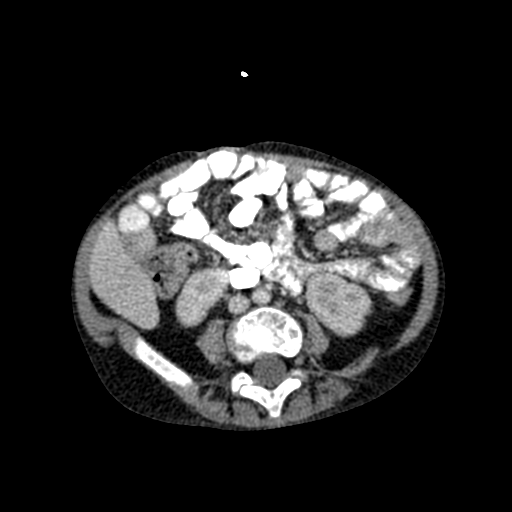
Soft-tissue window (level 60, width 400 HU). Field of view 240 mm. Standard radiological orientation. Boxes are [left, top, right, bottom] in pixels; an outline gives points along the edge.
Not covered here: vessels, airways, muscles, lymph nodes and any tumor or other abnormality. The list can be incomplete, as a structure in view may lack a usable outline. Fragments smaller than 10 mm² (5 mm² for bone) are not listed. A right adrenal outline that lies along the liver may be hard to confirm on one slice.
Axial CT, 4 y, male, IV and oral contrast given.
Anatomy:
[{"structure": "liver", "location": ["outline 110,218 113,218 121,245 147,275 153,286 158,318 151,328 141,327 113,310 99,297 90,283 90,254 102,227"]},
{"structure": "small intestine", "location": ["outline 214,150 288,160 363,181 388,202 409,228 417,244 420,265 400,291 381,290 321,269 308,275 301,293 294,297 284,287 263,276 256,286 236,289 230,283 227,262 220,253 195,239 174,239 175,233 166,233 173,220 166,210 151,223 157,239 163,243 131,255 119,232 118,215 123,205 140,192 156,188 with a hole 211,177 234,180 229,192 240,199 228,211 227,220 235,228 246,228 254,221 263,206 260,194 274,199 278,216 269,242 260,240 238,244 222,237 211,227 203,212 195,206 201,188 with a hole 335,203 355,207 357,211 348,218 316,230 311,238 313,246 328,254 354,239 364,245 377,246 380,252 376,256 351,256 313,263 298,256 295,220 300,217 312,223 323,217"]},
{"structure": "large intestine", "location": ["outline 180,240 184,240 194,246 197,251 197,261 173,296 165,300 157,296 152,280 134,258 138,254 151,251 162,244 172,244", "[387, 286, 413, 307]"]},
{"structure": "right kidney", "location": ["[177, 268, 228, 327]"]},
{"structure": "left kidney", "location": ["outline 320,272 338,276 348,283 356,284 366,292 370,300 371,313 364,316 365,321 362,327 355,333 349,336 340,335 324,325 310,309 306,298 306,286 310,277"]},
{"structure": "bones", "location": ["outline 138,339 141,340 163,359 183,372 189,378 190,382 185,385 182,385 174,381 170,381 142,360 136,352", "outline 240,373 246,374 251,379 251,384 253,386 259,386 267,390 270,393 271,397 274,396 273,391 288,378 296,378 300,381 300,384 298,387 290,391 285,396 279,408 279,414 276,416 272,416 270,414 270,410 264,405 250,397 242,395 238,389 236,391 232,389 232,380", "outline 264,307 279,310 290,317 298,326 301,332 301,342 298,351 294,355 287,356 276,351 261,351 250,359 242,359 238,356 240,352 248,353 253,350 247,344 236,342 234,333 238,329 237,323 250,312"]},
{"structure": "skin surface", "location": ["outline 265,141 312,148 348,162 385,183 417,212 430,230 443,263 444,301 435,334 417,365 394,387 362,405 322,419 273,429 236,431 168,423 136,413 120,403 104,386 76,327 71,303 71,278 81,238 103,203 153,161 180,151"]}]